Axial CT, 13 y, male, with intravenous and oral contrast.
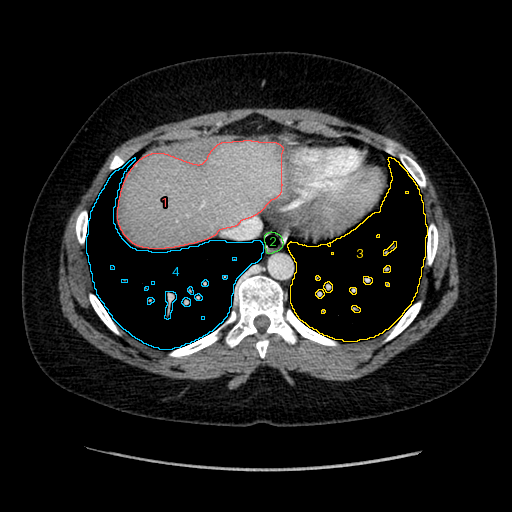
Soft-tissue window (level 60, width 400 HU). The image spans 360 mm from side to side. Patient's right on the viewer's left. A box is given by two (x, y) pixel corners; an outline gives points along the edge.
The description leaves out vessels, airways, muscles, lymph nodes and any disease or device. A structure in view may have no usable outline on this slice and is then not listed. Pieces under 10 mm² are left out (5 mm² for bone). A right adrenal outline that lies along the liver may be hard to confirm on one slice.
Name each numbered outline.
1: liver
2: esophagus
3: left lung
4: right lung
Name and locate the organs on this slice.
Vertebral canal: (254, 315)-(269, 329)
Right lung: outline (134, 157) (123, 174) (113, 208) (115, 227) (131, 247) (166, 252) (197, 246) (209, 240) (260, 240) (263, 244) (261, 258) (236, 279) (231, 306) (223, 321) (202, 337) (172, 349) (159, 349) (143, 343) (112, 318) (96, 294) (86, 253) (90, 211) (110, 175) with a hole (166, 291) (176, 295) (167, 319) (164, 317) with a hole (185, 297) (190, 300) (188, 306) (181, 302); area 72.1 cm²
Left lung: outline (388, 157) (394, 158) (407, 171) (423, 202) (427, 235) (417, 292) (402, 315) (382, 333) (357, 341) (334, 339) (309, 327) (292, 308) (290, 285) (296, 263) (287, 244) (290, 241) (307, 246) (326, 244) (378, 212) (392, 179) with a hole (394, 241) (396, 246) (384, 255) (383, 251) with a hole (364, 276) (370, 277) (372, 281) (366, 284) (363, 281) with a hole (328, 281) (332, 285) (329, 292) (323, 287) with a hole (319, 289) (324, 293) (320, 298) (315, 294); area 71.8 cm²
Heart: outline (301, 140) (353, 144) (374, 155) (386, 172) (386, 184) (377, 202) (339, 235) (317, 239) (300, 237) (282, 231) (267, 217) (270, 204) (283, 191) (284, 151) (289, 144); area 44.0 cm²
Esophagus: (264, 231)-(283, 253); area 1.7 cm²
Liver: outline (243, 140) (276, 142) (283, 147) (281, 192) (260, 212) (235, 226) (220, 229) (207, 239) (174, 247) (142, 247) (123, 234) (117, 220) (118, 200) (128, 172) (139, 159) (151, 153) (164, 153) (198, 165) (217, 144); area 64.9 cm²
Bone: (76, 212)-(87, 242); outline (90, 295) (93, 295) (99, 301) (115, 326) (118, 332) (117, 333) (112, 330) (96, 312) (90, 301); (110, 156)-(123, 168); outline (215, 331) (217, 331) (215, 334) (216, 339) (211, 344) (184, 356) (171, 355) (175, 350) (187, 346); outline (254, 276) (262, 276) (272, 280) (281, 289) (281, 306) (283, 309) (281, 314) (294, 335) (295, 340) (293, 343) (287, 341) (278, 333) (269, 333) (267, 331) (270, 319) (264, 313) (258, 314) (253, 319) (253, 325) (256, 329) (254, 333) (244, 336) (233, 346) (227, 342) (229, 334) (241, 317) (239, 290) (249, 278); (227, 320)-(232, 322); (256, 340)-(268, 357); outline (288, 310) (291, 311) (294, 316) (306, 327) (331, 340) (335, 344) (324, 345) (304, 337) (286, 318); outline (417, 303) (419, 303) (420, 306) (414, 318) (398, 334) (387, 340) (387, 338) (405, 313) (413, 305); outline (404, 154) (414, 161) (420, 168) (425, 179) (424, 185) (420, 185) (418, 183) (402, 162) (401, 155); (428, 225)-(438, 263)
Body surface (skin): outline (279, 51) (336, 58) (386, 78) (423, 111) (469, 172) (489, 215) (497, 265) (495, 329) (482, 364) (457, 388) (417, 407) (362, 421) (302, 429) (255, 424) (225, 429) (152, 421) (100, 407) (66, 392) (45, 374) (34, 358) (22, 313) (22, 257) (26, 231) (38, 195) (51, 171) (89, 116) (129, 80) (188, 60)